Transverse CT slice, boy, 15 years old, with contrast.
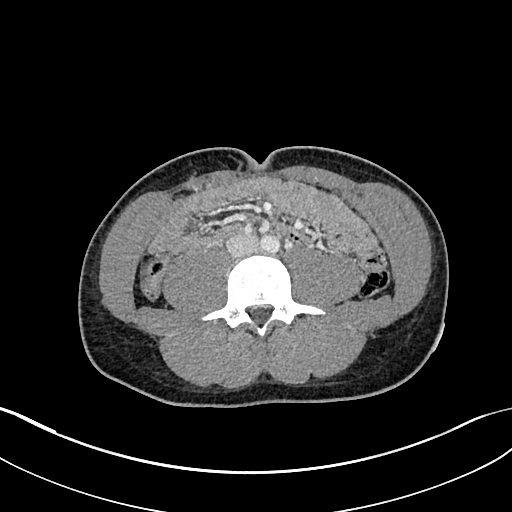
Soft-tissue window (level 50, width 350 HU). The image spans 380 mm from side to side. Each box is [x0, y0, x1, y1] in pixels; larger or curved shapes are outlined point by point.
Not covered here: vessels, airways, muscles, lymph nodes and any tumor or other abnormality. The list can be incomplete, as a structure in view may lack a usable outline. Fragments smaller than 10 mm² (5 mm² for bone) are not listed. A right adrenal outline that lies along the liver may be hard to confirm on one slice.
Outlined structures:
Small intestine: outline 258,176 295,180 336,195 369,226 383,248 387,266 366,269 352,255 334,249 311,222 284,214 261,198 197,212 193,220 202,230 214,230 233,222 242,224 241,229 203,248 158,253 146,249 190,196; [270, 222, 309, 244]. The large intestine is at [138, 253, 169, 302]; [358, 269, 390, 299]. The bones are at outline 252,256 267,256 278,260 289,275 291,298 296,303 309,305 324,312 297,313 287,324 282,320 270,319 274,307 266,303 246,306 244,311 250,321 241,322 235,327 230,326 223,317 203,319 209,313 220,310 226,305 230,272 242,260; [258, 324, 266, 335]. The skin surface is at outline 291,146 330,148 368,160 405,182 432,211 447,252 447,301 441,336 423,365 396,387 368,397 317,403 245,404 240,407 172,405 101,373 89,359 82,342 78,291 90,241 120,197 153,169 189,152 225,147 260,159.